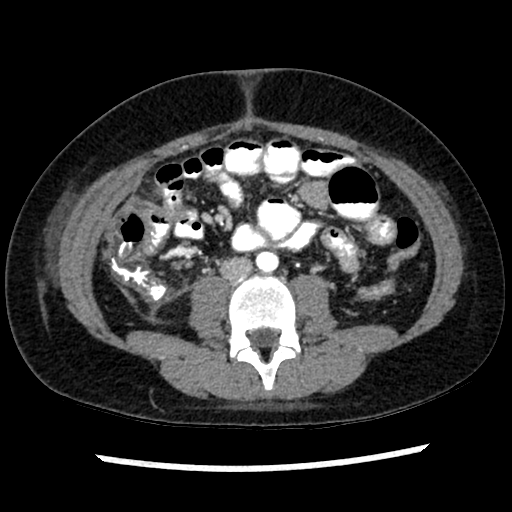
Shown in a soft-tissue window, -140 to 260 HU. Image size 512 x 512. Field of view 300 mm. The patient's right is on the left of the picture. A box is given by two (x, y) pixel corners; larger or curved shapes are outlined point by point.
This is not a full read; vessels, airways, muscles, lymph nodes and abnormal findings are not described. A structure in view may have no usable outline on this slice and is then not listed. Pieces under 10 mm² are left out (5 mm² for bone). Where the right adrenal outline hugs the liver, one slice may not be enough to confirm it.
Pediatric CT, axial slice, 10-year-old boy, IV contrast given.
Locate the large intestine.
Outline (130, 207) (136, 208) (143, 214) (148, 233) (146, 241) (129, 254) (124, 259) (124, 263) (126, 265) (139, 262) (146, 264) (173, 289) (173, 293) (153, 310) (148, 309) (143, 298) (136, 291) (116, 281) (112, 277) (108, 265) (107, 241) (110, 228) (118, 213) (122, 209); outline (315, 217) (320, 218) (323, 221) (323, 225) (302, 251) (298, 253) (293, 253) (286, 250) (268, 248) (268, 246) (284, 239) (291, 234) (303, 220); (355, 276)-(397, 302); (385, 214)-(421, 273).
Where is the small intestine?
Outline (243, 136) (264, 142) (277, 136) (287, 136) (302, 149) (318, 146) (355, 156) (378, 184) (378, 211) (393, 218) (395, 234) (391, 243) (371, 243) (363, 232) (362, 222) (342, 219) (331, 205) (320, 211) (304, 203) (296, 192) (296, 188) (308, 178) (301, 170) (293, 180) (281, 184) (271, 181) (263, 172) (233, 175) (243, 193) (243, 202) (237, 209) (230, 207) (214, 182) (188, 177) (184, 181) (183, 202) (197, 209) (199, 219) (204, 223) (203, 237) (200, 240) (185, 239) (171, 232) (154, 256) (127, 263) (126, 259) (150, 236) (148, 219) (139, 203) (153, 192) (155, 168) (169, 160) (180, 161) (209, 145) (226, 146); outline (270, 196) (282, 196) (289, 204) (300, 210) (302, 212) (300, 221) (288, 234) (277, 241) (245, 253) (233, 252) (229, 246) (233, 230) (241, 222) (255, 222) (258, 204); (320, 225)-(361, 274).
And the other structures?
- Bones: outline (255, 276) (270, 276) (281, 282) (287, 288) (295, 310) (294, 329) (300, 350) (294, 357) (280, 362) (271, 389) (265, 388) (262, 377) (249, 362) (239, 361) (236, 354) (233, 357) (230, 355) (232, 325) (229, 308) (232, 295) (244, 281) with a hole (262, 325) (282, 331) (280, 345) (268, 364) (259, 360) (244, 334) (247, 329)
- Skin surface: outline (250, 68) (316, 70) (345, 78) (384, 96) (419, 120) (451, 152) (476, 188) (501, 252) (505, 277) (503, 316) (495, 342) (481, 365) (443, 395) (391, 415) (355, 423) (286, 429) (182, 427) (129, 419) (80, 405) (49, 389) (22, 357) (8, 318) (1, 277) (18, 214) (47, 166) (97, 118) (146, 88) (187, 74)